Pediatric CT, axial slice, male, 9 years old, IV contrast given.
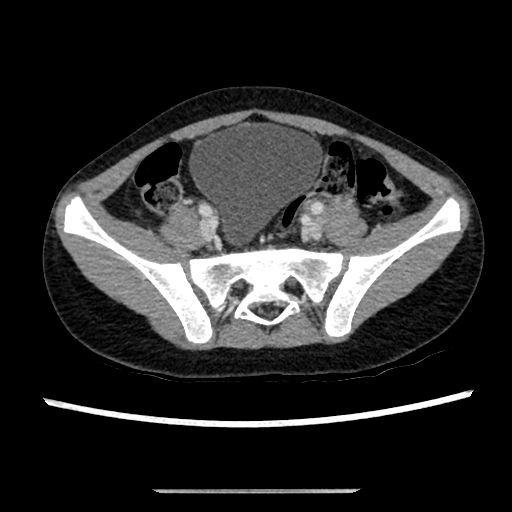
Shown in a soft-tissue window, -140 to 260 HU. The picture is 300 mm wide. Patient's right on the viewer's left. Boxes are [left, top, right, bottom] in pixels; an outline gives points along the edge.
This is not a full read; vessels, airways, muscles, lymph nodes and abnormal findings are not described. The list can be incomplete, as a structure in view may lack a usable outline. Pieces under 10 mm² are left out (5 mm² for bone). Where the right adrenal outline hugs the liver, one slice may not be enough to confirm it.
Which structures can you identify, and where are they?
The large intestine is at outline 173,140 182,149 181,168 177,181 183,187 183,196 172,210 158,216 152,213 142,201 132,181 132,174 138,163 149,152; outline 331,139 348,141 357,158 373,155 381,159 386,164 390,177 403,193 403,211 396,217 386,218 371,207 358,207 326,195 314,195 300,206 292,232 288,236 281,236 277,223 282,210 316,184 322,169 326,144. The urinary bladder is at outline 256,122 288,127 311,136 321,146 323,156 314,183 284,204 251,240 234,245 223,233 219,208 196,187 189,158 196,144 206,136 231,126. Bones at outline 76,197 82,201 97,224 121,246 145,260 159,264 178,264 182,268 209,319 211,335 206,341 196,343 187,337 173,308 132,263 96,241 65,231 66,207; outline 286,249 340,254 342,263 320,300 302,306 278,322 273,321 288,306 286,300 253,301 248,305 253,314 267,323 237,317 236,304 227,301 219,307 212,305 190,273 192,260 with a hole 290,275 305,290 301,297 291,300 279,289 279,285 with a hole 239,278 253,286 240,302 227,291 230,284; outline 449,199 453,199 459,206 459,228 429,237 396,258 372,282 362,296 352,316 349,330 342,335 330,335 326,330 327,310 348,268 350,259 354,256 376,256 395,248 426,225. The skin surface is at outline 232,86 280,86 328,98 413,142 460,177 479,212 484,255 473,295 448,329 403,359 370,371 215,380 181,379 130,369 93,353 67,330 50,300 42,269 46,224 61,189 86,164 160,113 198,94.